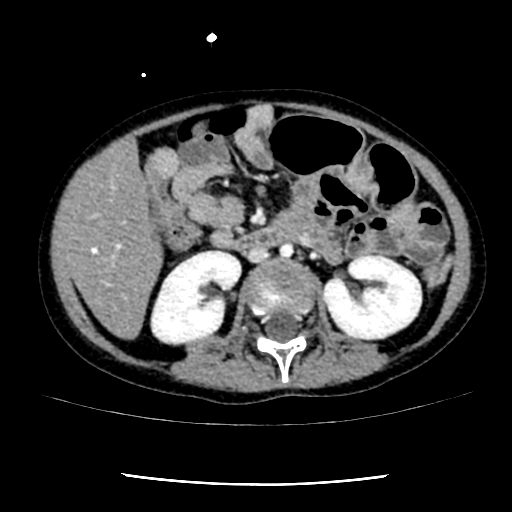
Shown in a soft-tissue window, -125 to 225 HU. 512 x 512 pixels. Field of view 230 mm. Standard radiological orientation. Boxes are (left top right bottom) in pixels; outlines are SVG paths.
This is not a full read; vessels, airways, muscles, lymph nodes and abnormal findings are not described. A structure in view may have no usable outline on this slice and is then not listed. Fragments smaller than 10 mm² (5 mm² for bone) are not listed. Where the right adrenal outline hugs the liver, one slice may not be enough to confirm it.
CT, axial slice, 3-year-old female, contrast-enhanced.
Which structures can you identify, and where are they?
- Spinal canal: (265 314 297 342)
- Liver: outline M131 138L135 143L149 214L162 250V262L139 331L133 339L123 340L103 325L82 296L68 267L66 242L70 218L80 192L102 162Z
- Duodenum: (233 227 291 249)
- Small intestine: outline M246 104L280 107L284 113L275 118L264 135L265 151L273 169L254 167L232 137L226 134L223 137L237 173L212 176L204 184L208 194L218 196L230 192L245 208V222L232 228L230 250L210 243L209 237L214 228L188 215L160 170L145 160L158 147L173 150L179 147L175 131L184 119Z; outline M330 167L340 168L359 181L375 211L382 216L411 202H434L442 211L451 234L448 245L436 261L420 265L402 255L368 252L330 265L318 250L294 243L284 227L268 224L288 206L296 180L309 178Z with a hole M348 223L353 227L343 246L339 240L326 237L328 229L342 232Z
- Large intestine: outline M149 165L158 170L179 208L203 233L201 241L188 251L173 253L154 221L144 179V169Z; outline M296 113L345 122L361 130L368 144L379 140L394 147L414 169V194L391 211L381 213L365 185L342 167L330 165L305 177L282 169L268 153L267 136L279 118Z; (424 252 453 290)
- Right kidney: outline M206 250L227 252L235 256L241 265V275L230 289H222L214 280L205 281L197 288L198 305L210 298H222L225 301L222 323L213 333L193 341L179 345L162 343L153 335L150 326V314L160 285L176 266Z
- Left kidney: outline M367 255L384 256L401 264L416 276L422 291L421 306L412 322L403 330L380 339L356 338L346 334L334 322L323 298L324 285L333 277L340 278L358 302L362 300L364 288L384 289L388 283L385 280L354 279L349 275L348 264Z
- Bones: outline M300 336L303 337L306 342V345L302 350L297 351L292 356L287 369L288 380L284 382L282 381V372L277 360L269 352L261 351L257 347L258 340L262 337L284 344Z
- Skin surface: outline M258 89L310 90L352 101L397 126L443 163L469 198L483 236L485 282L474 312L458 334L423 364L379 386L348 395L220 404L140 387L98 369L78 355L58 333L40 290V231L60 179L96 138L141 110L195 94Z